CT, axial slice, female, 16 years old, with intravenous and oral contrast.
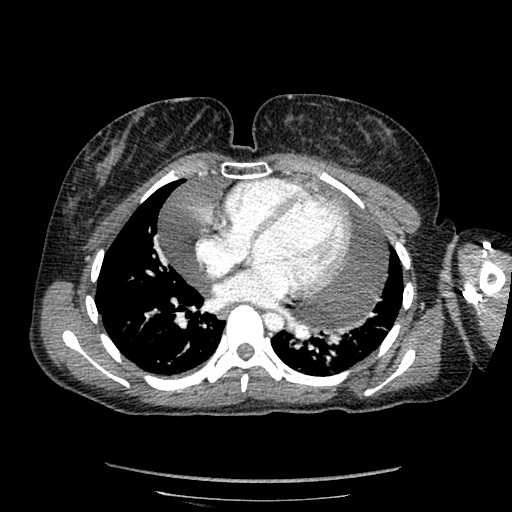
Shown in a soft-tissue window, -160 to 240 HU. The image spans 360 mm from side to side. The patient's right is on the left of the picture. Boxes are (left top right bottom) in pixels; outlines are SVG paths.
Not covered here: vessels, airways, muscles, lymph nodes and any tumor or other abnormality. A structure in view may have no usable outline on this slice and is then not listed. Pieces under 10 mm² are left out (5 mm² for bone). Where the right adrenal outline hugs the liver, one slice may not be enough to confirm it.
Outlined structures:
Spinal canal: outline M241 344H249L253 348V354L247 359H243L237 353V347Z. Right lung: outline M171 183L176 185L161 204L154 229L150 225L147 227L151 236V257L157 260L160 272L174 271L201 297V304L186 305L171 295L169 316L181 331L188 327L193 317L197 326L204 330H212L215 320L222 323V328L217 344L203 360L184 367L176 364L192 344L188 339L163 365L156 359L158 365L150 368L126 355L114 342L96 305V294L106 253L138 208L157 190Z with a hole M146 268L156 276L152 278L145 274L143 270Z with a hole M155 305L163 311L138 332L143 312Z. The left lung is at outline M392 252L397 255L402 267L401 307L393 325L375 350L351 367L329 375H311L299 371L277 355L271 339L280 331L291 334L298 342L317 337L329 344H336L345 334L371 317L380 299Z. The heart is at outline M266 177L290 178L322 186L345 203L350 216L349 250L337 276L316 293L292 301L258 303L226 297L209 285L196 258L198 227L213 199L237 183Z. Esophagus at (217 304 234 318). Right breast at outline M180 97H205L222 103L233 124L230 144L222 150L194 151L167 163L108 215L84 249L70 250L63 246L55 232V210L62 184L81 150L99 131L127 112L153 102Z. The left breast is at outline M287 94H321L350 99L383 112L404 127L426 153L435 174L438 208L434 220H426L408 199L393 188L324 159L297 152L259 154L253 140L254 115L267 100Z. The bones are at outline M66 330H69L73 333L80 347L87 356L106 371L125 380L129 385L126 386L109 377L77 350L72 349L66 345L62 337L63 333Z; outline M88 296L93 300L97 311V320L95 322L90 318L87 313L85 300Z; outline M100 250L103 251L101 265L97 277L94 281H92L91 267L96 255Z; outline M102 334L107 336L118 350L120 355V361H116L108 353L101 341L100 336Z; outline M172 170L174 171V175L177 178L161 185L142 201V196L157 181Z; outline M245 305L259 316L263 337L269 339L274 353L288 367L307 376L325 377L346 372L345 377L331 386H311L288 381L283 376L277 380L258 365L232 366L213 382L206 376L197 384L181 390H159L148 383L145 377L147 375L168 380L179 379L204 367L226 333L228 318L236 308Z with a hole M244 342L254 349L253 355L247 361L236 353V348Z; outline M257 160H262L271 171L263 179L232 178L220 174L217 170L218 164L223 161L234 163H250Z; (241 374 248 391); outline M322 172L326 173L349 189L363 203V207L358 205L340 189L321 179L319 174L320 175Z; outline M410 349H412L415 352V357L407 369L385 383L379 389L371 394L365 395L364 393L366 390L372 389L380 385L396 371L406 351Z; outline M397 324L400 327L396 338L386 352L382 355H379V350L384 339L392 328Z; outline M397 242H399L407 252L410 260L409 267L407 268L402 263L396 251L395 245Z; outline M409 283L413 287L414 293L409 307L405 308L403 305V294L405 287Z; outline M487 261L497 266L503 272L506 279L501 289L492 295L486 294L480 287L479 273L482 268V264Z. Skin surface at outline M284 94L337 96L365 104L389 116L414 137L427 155L437 179L442 216L462 229L493 230L510 238V296L487 361L459 389L442 399L404 403L362 413L333 410L261 415H132L106 407L53 381L36 361L30 346L34 287L58 192L70 165L85 144L126 112L151 102L188 96L212 98L221 103L231 117L236 139L245 143L252 135L253 115L257 108Z.